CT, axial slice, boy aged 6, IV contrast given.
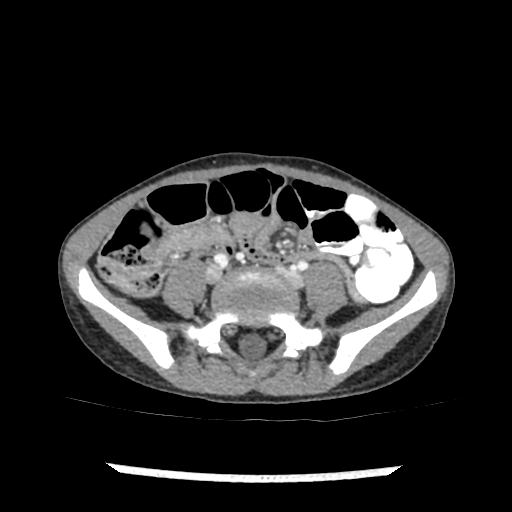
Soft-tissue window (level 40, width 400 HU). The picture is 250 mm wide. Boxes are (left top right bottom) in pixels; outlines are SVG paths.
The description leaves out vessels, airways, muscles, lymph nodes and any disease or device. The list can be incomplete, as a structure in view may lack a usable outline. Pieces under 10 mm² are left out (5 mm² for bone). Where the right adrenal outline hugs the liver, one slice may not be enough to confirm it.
Structures:
- Small intestine: (162 222 234 257); (208 170 269 216); outline M293 178L321 182L363 195L393 220L413 257L411 275L396 297L383 303L370 301L356 286V265L343 255L315 249L298 241L297 230L279 222L276 195Z
- Large intestine: outline M189 181L207 182L208 215L196 223L164 225L165 233L160 245L162 281L157 293L151 298L136 297L104 281L96 269V259L102 244L122 216L136 204L146 208L145 195L151 189Z; outline M259 166H264L286 177V182L274 196L277 226L267 248L271 252L281 255L317 251L340 257L353 274L355 289L367 302L356 301L349 295L342 271L335 262L300 258L268 265L253 261L246 256L234 237L228 220L235 215L254 214L268 202L270 183L265 175L255 171Z
- Bones: outline M83 268L88 273L96 289L111 304L130 317L154 327L165 334L167 348L173 360L167 368L162 367L157 363L142 341L126 325L104 309L89 302L80 295L78 280L80 270Z; outline M226 313L234 315L237 318V320L223 323L220 326V339L217 343L220 350L218 352L208 351L207 347L200 345L199 341L196 338H192L189 336L188 330L190 327L200 329L212 322L217 315Z; outline M276 313L292 314L294 319L302 327L306 329L319 330L321 333V339L315 345H307L303 349H298L296 351L297 355L295 356L284 355V352L287 348L285 343V332L280 327L270 322V315Z; outline M430 271L434 275L436 284L435 299L385 327L360 349L345 371L338 374L334 373L330 364L336 356L341 338L348 333L376 324L402 308L413 297Z
- Skin surface: outline M222 153L301 157L328 164L371 186L419 218L442 238L453 261V294L439 337L415 368L384 387L348 397L285 404L218 403L168 393L132 381L109 368L87 348L68 318L60 292L58 260L69 232L90 213L123 192L182 163Z